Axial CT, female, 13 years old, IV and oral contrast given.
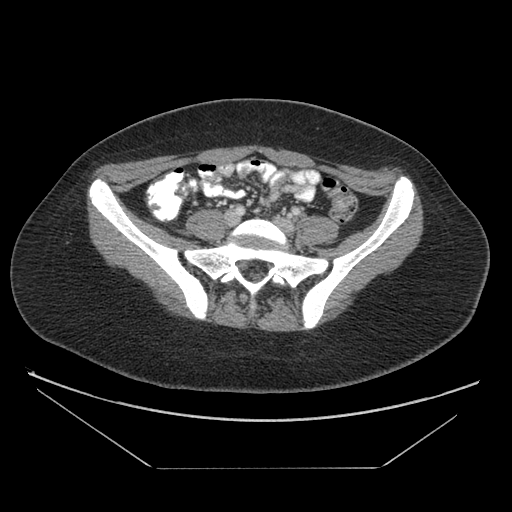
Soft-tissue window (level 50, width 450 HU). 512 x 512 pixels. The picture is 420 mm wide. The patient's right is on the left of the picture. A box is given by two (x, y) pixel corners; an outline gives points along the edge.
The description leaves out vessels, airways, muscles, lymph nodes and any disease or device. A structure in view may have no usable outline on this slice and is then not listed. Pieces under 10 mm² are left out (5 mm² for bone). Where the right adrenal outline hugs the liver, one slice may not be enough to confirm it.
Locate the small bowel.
Outline (247, 158) (267, 160) (278, 169) (285, 167) (317, 170) (320, 179) (315, 185) (313, 199) (309, 202) (301, 202) (295, 199) (292, 192) (283, 192) (273, 203) (261, 203) (258, 199) (269, 193) (268, 184) (261, 180) (255, 170) (252, 170) (243, 179) (239, 179) (235, 169) (228, 178) (224, 177) (221, 182) (226, 188) (245, 190) (246, 194) (243, 197) (232, 199) (225, 196) (206, 197) (203, 194) (197, 164) (223, 165) (240, 162).
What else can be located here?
- Large bowel: (144, 166)-(198, 222); (320, 176)-(357, 224)
- Bone: outline (98, 179) (108, 186) (124, 213) (142, 233) (155, 242) (177, 251) (178, 261) (199, 282) (206, 295) (207, 307) (204, 317) (199, 318) (191, 311) (178, 284) (153, 258) (127, 238) (92, 203) (89, 190); outline (230, 243) (254, 250) (275, 250) (306, 258) (324, 259) (327, 266) (320, 273) (312, 273) (303, 278) (294, 287) (285, 278) (282, 279) (283, 283) (280, 283) (274, 281) (274, 277) (271, 276) (252, 293) (235, 277) (225, 282) (221, 280) (224, 273) (215, 279) (212, 278) (200, 267) (191, 263) (185, 255) (186, 250) (217, 248) with a hole (252, 257) (258, 257) (274, 264) (268, 275) (257, 283) (246, 281) (234, 264) (238, 259); outline (256, 219) (265, 220) (272, 223) (283, 233) (285, 237) (285, 242) (280, 243) (276, 240) (256, 235) (254, 233) (233, 233) (234, 230) (241, 223) (248, 220); outline (402, 177) (411, 183) (414, 193) (407, 217) (374, 250) (351, 268) (328, 296) (317, 322) (311, 327) (306, 327) (302, 310) (306, 295) (330, 274) (334, 266) (333, 261) (337, 257) (359, 247) (377, 229) (387, 211) (394, 187)
- Body surface (skin): outline (226, 98) (272, 98) (314, 104) (380, 128) (420, 152) (473, 213) (487, 239) (487, 278) (475, 313) (466, 327) (429, 355) (385, 375) (344, 387) (295, 393) (234, 393) (159, 387) (108, 371) (37, 335) (20, 314) (10, 283) (14, 245) (35, 208) (80, 155) (108, 136) (169, 110)